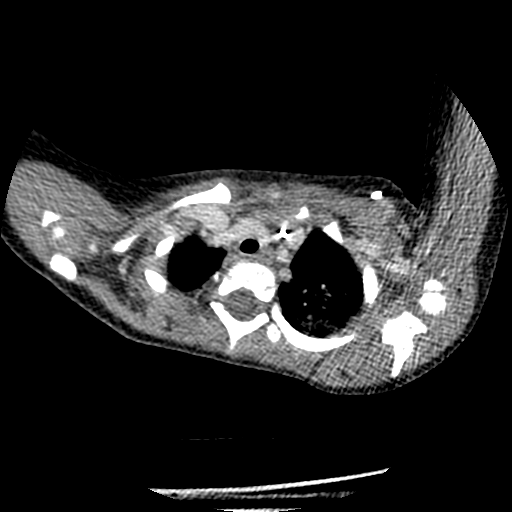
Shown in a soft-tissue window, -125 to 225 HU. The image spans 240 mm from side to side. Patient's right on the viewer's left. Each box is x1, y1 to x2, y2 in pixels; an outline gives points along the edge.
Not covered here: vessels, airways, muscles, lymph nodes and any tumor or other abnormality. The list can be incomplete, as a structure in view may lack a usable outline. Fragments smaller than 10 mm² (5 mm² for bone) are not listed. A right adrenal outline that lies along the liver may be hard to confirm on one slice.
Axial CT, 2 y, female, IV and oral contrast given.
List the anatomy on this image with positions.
- Spinal canal: x1=227 y1=289 x2=258 y2=321
- Right lung: outline [192, 234, 196, 234, 209, 243, 221, 247, 226, 255, 221, 268, 210, 282, 202, 289, 187, 294, 176, 290, 170, 285, 165, 274, 165, 263, 174, 245]; 5.7 cm²
- Left lung: outline [315, 228, 350, 253, 361, 273, 363, 285, 360, 312, 345, 327, 323, 337, 309, 335, 293, 327, 282, 314, 276, 296, 279, 284, 289, 274, 294, 253]; 14.7 cm²
- Esophagus: x1=250 y1=245 x2=276 y2=264
- Bones: x1=42 y1=212 x2=58 y2=225; x1=50 y1=254 x2=76 y2=278; x1=56 y1=229 x2=62 y2=235; x1=115 y1=239 x2=130 y2=251; x1=145 y1=270 x2=165 y2=292; x1=155 y1=237 x2=174 y2=256; outline [219, 183, 223, 184, 229, 191, 230, 198, 226, 203, 198, 202, 189, 203, 186, 206, 176, 205, 183, 198, 193, 195, 195, 193, 210, 190]; outline [212, 302, 221, 304, 225, 311, 234, 319, 241, 322, 251, 321, 256, 316, 262, 313, 267, 315, 268, 320, 256, 329, 241, 336, 236, 340, 234, 345, 230, 347, 230, 335, 228, 333, 227, 328, 211, 306]; x1=218 y1=263 x2=275 y2=301; outline [275, 305, 283, 318, 295, 330, 308, 337, 329, 339, 332, 337, 339, 338, 352, 335, 352, 338, 337, 347, 322, 351, 308, 351, 296, 348, 289, 342, 287, 342, 286, 337, 281, 331, 279, 333, 278, 339, 274, 342, 268, 337, 267, 331, 272, 324, 275, 325, 278, 330, 280, 329, 276, 321, 272, 317, 272, 309]; x1=296 y1=207 x2=308 y2=218; x1=324 y1=222 x2=342 y2=242; x1=363 y1=267 x2=378 y2=302; outline [405, 311, 409, 312, 417, 318, 425, 326, 426, 330, 424, 332, 416, 333, 412, 336, 412, 351, 402, 363, 398, 373, 394, 376, 392, 375, 392, 368, 395, 359, 393, 350, 394, 345, 392, 343, 386, 343, 382, 340, 382, 330, 389, 320, 395, 319]; x1=419 y1=279 x2=445 y2=314
- Skin surface: outline [442, 85, 461, 104, 483, 139, 499, 179, 509, 219, 487, 297, 468, 335, 438, 365, 395, 389, 367, 395, 335, 394, 283, 375, 131, 340, 67, 297, 1, 241, 1, 209, 18, 162, 35, 138, 45, 138, 87, 163, 132, 175, 217, 168, 373, 175, 394, 183, 417, 204, 421, 200, 420, 179, 430, 103]